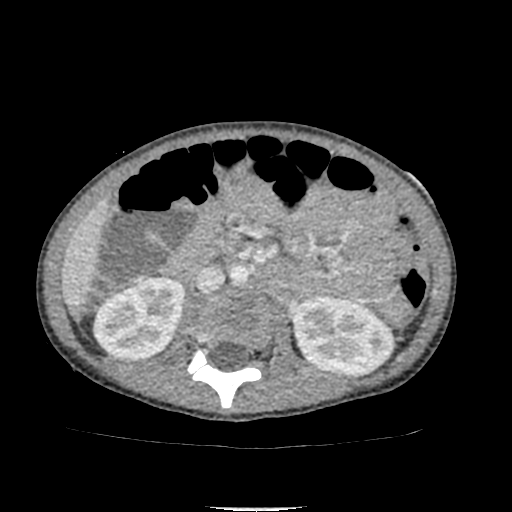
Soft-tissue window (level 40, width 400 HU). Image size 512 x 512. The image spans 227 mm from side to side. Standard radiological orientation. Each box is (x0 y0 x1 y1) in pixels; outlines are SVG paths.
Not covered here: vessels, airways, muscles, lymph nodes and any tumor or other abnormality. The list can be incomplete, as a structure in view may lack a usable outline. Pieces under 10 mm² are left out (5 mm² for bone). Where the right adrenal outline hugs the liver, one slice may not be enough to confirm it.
CT, axial slice, 4 y, male, IV contrast given.
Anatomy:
[{"structure": "liver", "location": ["outline M105 197H107L108 202L89 287L79 311L73 315L67 306L63 291L62 269L64 256L68 244L81 221Z"]},
{"structure": "duodenum", "location": ["(198 253 241 268)"]},
{"structure": "small bowel", "location": ["outline M279 154L286 155L310 184L323 182L334 191L355 193L369 190L379 182L395 199L399 207L394 223L404 240L399 249L394 279L410 318L406 326L395 328L358 303L343 297L318 294L283 303L248 286L247 278L255 266L280 253L281 246L277 242L263 245L249 241L233 254L220 251L206 253L197 260L195 271L187 277L177 278L162 272L199 229L205 206L222 191L224 173L244 162L255 163Z"]},
{"structure": "large bowel", "location": ["outline M252 134L298 138L326 146L364 162L374 173L375 180L367 189L342 191L323 180L310 182L285 153L256 161L244 160L221 173L219 193L204 204L197 228L161 271L126 285L106 299L94 313L83 314L108 208L122 180L143 162L170 148Z", "outline M401 210L409 215L415 226L425 250L430 271L427 295L421 309L415 315L408 312L396 281L400 252L406 242L404 234L396 224V214Z"]},
{"structure": "right kidney", "location": ["outline M154 278L173 280L183 290L182 307L171 338L163 348L148 356L126 357L108 352L94 335V321L98 311L119 292Z"]},
{"structure": "left kidney", "location": ["outline M315 297L346 300L383 322L393 339L387 359L375 369L360 375L334 373L310 362L296 341L293 315L302 302Z"]},
{"structure": "bone", "location": ["outline M199 350L204 355L206 363L221 372H234L244 368L253 367L259 370L261 376L257 380L242 382L234 392L231 405L229 407H223L219 394L209 384L193 379V374L188 371V367Z"]},
{"structure": "body surface (skin)", "location": ["outline M224 123H285L341 136L407 171L428 192L453 249L455 293L450 317L437 347L424 365L405 382L377 395L308 413L252 421H216L161 409L106 388L74 369L52 345L38 310L36 278L42 246L60 212L92 178L124 156L178 132Z"]}]